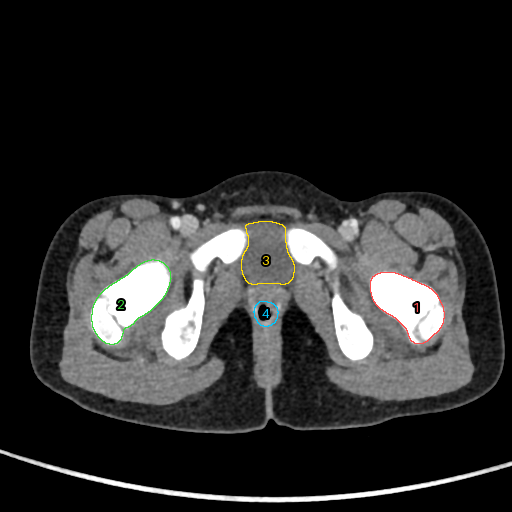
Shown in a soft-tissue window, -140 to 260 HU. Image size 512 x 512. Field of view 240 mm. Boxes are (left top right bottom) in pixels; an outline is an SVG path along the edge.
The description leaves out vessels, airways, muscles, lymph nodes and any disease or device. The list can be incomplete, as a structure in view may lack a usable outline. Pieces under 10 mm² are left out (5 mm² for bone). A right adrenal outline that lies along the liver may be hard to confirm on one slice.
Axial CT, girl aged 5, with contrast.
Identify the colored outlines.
1: left proximal femur
2: right proximal femur
3: urinary bladder
4: rectum
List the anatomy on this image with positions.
- Right proximal femur: outline M151 259L163 262L170 271L171 278L165 295L150 311L126 327L117 343H105L92 327L91 314L96 298L105 288L137 265Z; 8.6 cm²
- Urinary bladder: outline M258 221H272L285 227L286 247L294 264L293 277L288 283L251 284L245 280L242 274L241 259L248 245L245 225Z; 6.2 cm²
- Rectum: (253 301 278 326); 1.1 cm²
- Left proximal femur: outline M380 272L401 274L428 286L437 294L443 306V323L427 341L423 343L411 341L406 329L394 317L375 304L370 292V280L372 276Z; 7.5 cm²
- Other bones: outline M197 279L202 282L204 297L200 332L192 351L185 357L176 359L164 349L161 337L162 332L167 317L174 311L184 308L188 304L193 293L194 281Z; outline M231 229H239L245 234V242L241 253L229 263H225L218 256H215L210 260L202 271L197 269L192 261V254L212 238Z; outline M297 228L308 231L319 238L326 245L335 258V264L333 267L319 255H316L308 264H303L295 259L288 245L287 234L290 230Z; outline M336 294L352 313L358 315L362 319L372 335V348L368 354L361 359L353 360L349 358L339 346L335 331L332 308V300Z
- Skin surface: outline M255 171L293 174L346 199L387 192H428L449 200L465 212L487 245L497 283L506 353L493 386L479 398L455 409L395 419L369 427L301 431L273 426L241 434L192 433L129 423L88 411L47 387L32 366L30 332L44 257L62 223L74 211L99 198L122 194L190 195L233 176Z